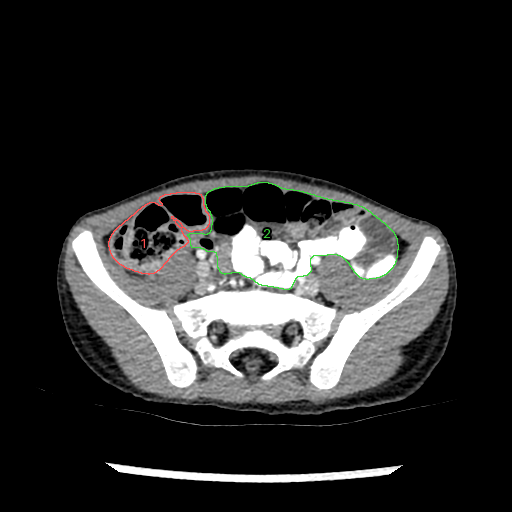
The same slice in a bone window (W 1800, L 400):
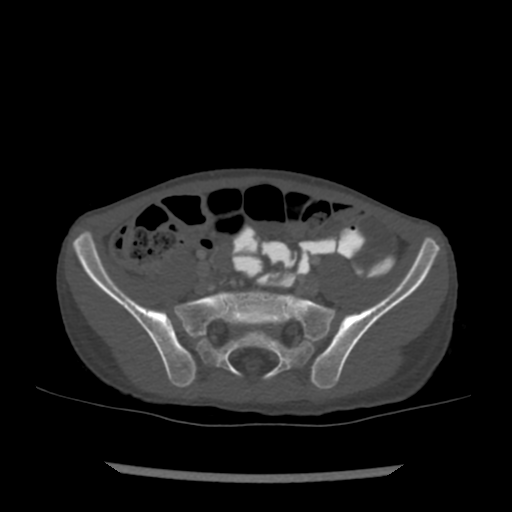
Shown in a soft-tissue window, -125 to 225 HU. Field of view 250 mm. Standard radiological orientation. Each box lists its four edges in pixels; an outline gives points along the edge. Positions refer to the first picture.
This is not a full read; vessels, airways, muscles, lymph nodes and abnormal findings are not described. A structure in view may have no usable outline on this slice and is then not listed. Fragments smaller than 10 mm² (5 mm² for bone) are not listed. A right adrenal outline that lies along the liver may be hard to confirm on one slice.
Axial CT, boy aged 6, contrast-enhanced.
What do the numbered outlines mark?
1: large intestine
2: small intestine
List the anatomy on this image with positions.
[{"structure": "large intestine", "location": ["outline (176, 192) (201, 194) (209, 215) (208, 226) (193, 231) (182, 227) (188, 242) (154, 273) (141, 273) (119, 264) (112, 257) (108, 246) (113, 231) (145, 204) (155, 202) (161, 205) (158, 199) (160, 196)"]},
{"structure": "small intestine", "location": ["outline (257, 182) (268, 182) (364, 207) (394, 232) (398, 244) (395, 264) (386, 274) (365, 279) (359, 277) (339, 255) (314, 255) (310, 259) (311, 271) (298, 276) (289, 289) (261, 285) (238, 272) (221, 273) (216, 253) (191, 247) (187, 234) (206, 234) (211, 229) (212, 218) (205, 204) (208, 191)"]},
{"structure": "bones", "location": ["outline (84, 231) (91, 233) (101, 262) (112, 281) (136, 303) (146, 308) (164, 311) (171, 320) (178, 341) (190, 353) (195, 363) (195, 377) (190, 384) (179, 387) (170, 381) (160, 355) (147, 332) (124, 307) (102, 291) (84, 271) (72, 247) (72, 242)", "outline (252, 290) (292, 294) (335, 310) (330, 329) (312, 343) (313, 351) (302, 366) (294, 364) (264, 379) (263, 376) (279, 363) (278, 356) (253, 345) (238, 347) (227, 358) (240, 376) (209, 361) (204, 362) (196, 349) (203, 337) (189, 335) (174, 312) (175, 306) (205, 296) with a hole (217, 318) (231, 324) (246, 325) (275, 325) (294, 318) (302, 324) (306, 339) (288, 349) (262, 331) (254, 330) (215, 349) (203, 336) (206, 325)", "outline (426, 237) (435, 240) (440, 249) (425, 279) (405, 299) (368, 328) (351, 350) (336, 383) (326, 389) (317, 387) (310, 378) (311, 366) (329, 345) (344, 316) (359, 313) (391, 293) (411, 267)"]},
{"structure": "skin surface", "location": ["outline (222, 170) (285, 172) (318, 178) (423, 220) (441, 232) (455, 265) (455, 309) (447, 347) (419, 389) (400, 401) (380, 406) (315, 416) (279, 416) (148, 402) (112, 387) (90, 370) (70, 340) (58, 298) (58, 261) (70, 229) (81, 217) (96, 209) (186, 176)"]}]